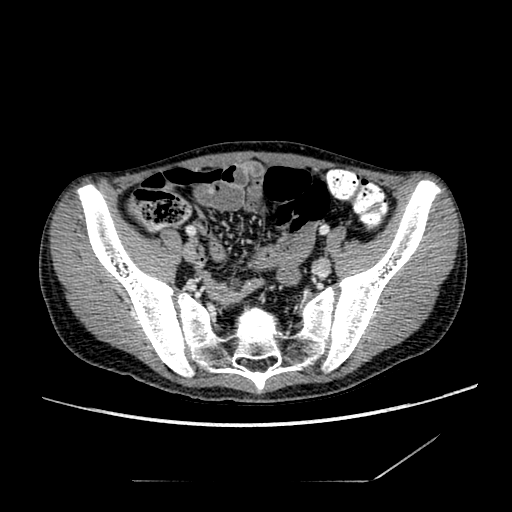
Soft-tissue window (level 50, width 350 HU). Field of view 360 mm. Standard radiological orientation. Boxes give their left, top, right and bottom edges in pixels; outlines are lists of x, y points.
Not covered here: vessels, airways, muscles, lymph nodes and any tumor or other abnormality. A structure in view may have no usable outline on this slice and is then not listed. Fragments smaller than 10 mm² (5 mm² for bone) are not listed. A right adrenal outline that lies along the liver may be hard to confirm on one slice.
Transverse CT slice, 14-year-old boy, IV and oral contrast given.
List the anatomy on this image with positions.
Small bowel at outline (245, 160) (307, 168) (325, 183) (331, 199) (330, 208) (315, 231) (313, 248) (299, 266) (301, 276) (293, 286) (282, 284) (274, 268) (254, 271) (248, 266) (250, 256) (260, 247) (272, 244) (277, 236) (269, 199) (263, 201) (262, 213) (253, 214) (243, 208) (225, 211) (200, 205) (191, 196) (189, 185) (172, 188) (138, 185) (140, 179) (175, 166) (217, 168); outline (200, 245) (205, 249) (205, 269) (224, 284) (235, 287) (243, 284) (250, 278) (258, 276) (261, 276) (265, 279) (264, 283) (230, 306) (221, 307) (215, 304) (209, 298) (195, 273) (196, 255); outline (210, 230) (220, 240) (226, 252) (225, 258) (216, 263) (211, 261) (208, 249) (207, 235). The large bowel is at outline (135, 189) (158, 189) (175, 192) (191, 206) (191, 214) (180, 223) (165, 226) (158, 231) (148, 231) (137, 225) (126, 211) (124, 203); outline (334, 168) (353, 171) (371, 180) (382, 189) (387, 203) (384, 217) (379, 226) (371, 229) (366, 227) (352, 207) (344, 199) (337, 199) (328, 189) (325, 175). The bone is at outline (423, 180) (432, 182) (439, 191) (431, 202) (422, 237) (414, 252) (380, 292) (373, 315) (351, 353) (332, 369) (324, 365) (332, 344) (330, 330) (323, 341) (323, 352) (312, 363) (270, 376) (261, 389) (237, 373) (206, 371) (193, 360) (185, 339) (183, 354) (193, 372) (191, 375) (176, 372) (160, 358) (138, 322) (127, 290) (104, 267) (92, 249) (78, 192) (80, 188) (91, 185) (102, 195) (128, 257) (143, 273) (172, 289) (170, 297) (184, 339) (178, 297) (187, 294) (209, 314) (215, 341) (195, 348) (193, 354) (212, 369) (239, 370) (241, 368) (233, 364) (232, 358) (240, 351) (241, 340) (238, 337) (221, 339) (232, 336) (239, 327) (241, 316) (255, 308) (271, 317) (277, 332) (284, 335) (289, 332) (287, 338) (272, 335) (281, 357) (279, 368) (302, 363) (311, 355) (311, 350) (321, 351) (320, 343) (309, 336) (303, 339) (290, 337) (304, 327) (304, 308) (324, 290) (331, 289) (330, 320) (334, 322) (342, 292) (340, 282) (373, 267) (385, 255) (414, 190) with a hole (267, 355) (275, 355) (278, 361) (264, 373) (251, 372) (234, 361) (239, 356) (257, 358). Body surface (skin) at outline (248, 140) (306, 144) (380, 168) (430, 172) (446, 184) (463, 223) (467, 272) (455, 317) (429, 351) (338, 395) (279, 405) (246, 405) (231, 401) (210, 403) (157, 391) (83, 361) (64, 344) (50, 319) (38, 273) (44, 226) (63, 190) (86, 174) (137, 168) (195, 148).